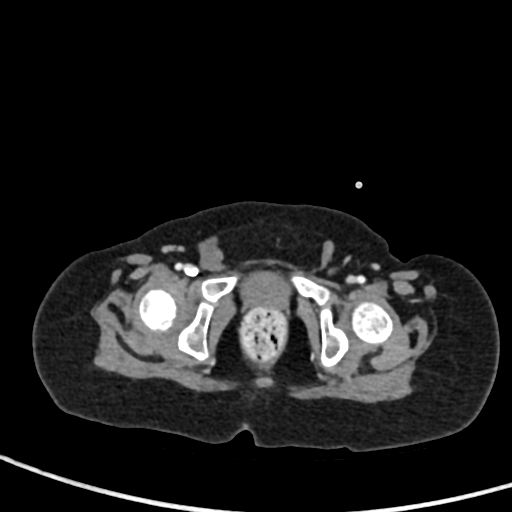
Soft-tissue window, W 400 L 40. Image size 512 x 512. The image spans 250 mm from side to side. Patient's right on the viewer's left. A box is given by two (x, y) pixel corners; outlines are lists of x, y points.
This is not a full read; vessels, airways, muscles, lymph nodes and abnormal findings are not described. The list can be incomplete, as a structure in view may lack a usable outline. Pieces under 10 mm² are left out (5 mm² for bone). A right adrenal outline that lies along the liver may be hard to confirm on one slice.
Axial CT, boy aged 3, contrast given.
Outlined structures:
[{"structure": "right proximal femur", "location": ["(139, 290)-(175, 330)"]},
{"structure": "rectum", "location": ["(239, 308)-(288, 362)"]},
{"structure": "prostate", "location": ["(240, 270)-(291, 309)"]},
{"structure": "left proximal femur", "location": ["(351, 301)-(392, 343)"]},
{"structure": "other bones", "location": ["outline (202, 303) (206, 303) (212, 306) (213, 308) (204, 335) (207, 356) (202, 360) (199, 360) (193, 355) (181, 350) (178, 346) (178, 339) (182, 331) (189, 326) (194, 320) (200, 304)", "(202, 277)-(236, 302)", "outline (294, 277) (303, 277) (325, 289) (328, 292) (328, 297) (325, 302) (320, 304) (313, 297) (302, 295) (293, 281)", "(321, 309)-(348, 366)"]},
{"structure": "skin surface", "location": ["outline (242, 201) (309, 204) (339, 210) (366, 224) (400, 256) (440, 255) (467, 268) (487, 293) (499, 332) (495, 379) (475, 418) (461, 430) (440, 439) (359, 452) (269, 448) (246, 437) (222, 443) (203, 443) (158, 431) (102, 425) (61, 409) (44, 387) (32, 351) (32, 330) (38, 307) (61, 271) (84, 254) (129, 240) (164, 222)"]}]